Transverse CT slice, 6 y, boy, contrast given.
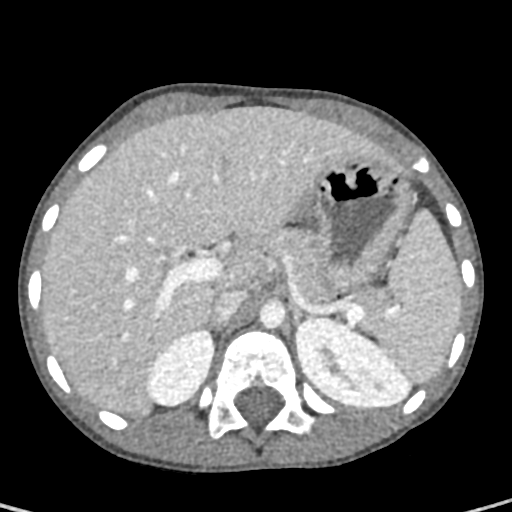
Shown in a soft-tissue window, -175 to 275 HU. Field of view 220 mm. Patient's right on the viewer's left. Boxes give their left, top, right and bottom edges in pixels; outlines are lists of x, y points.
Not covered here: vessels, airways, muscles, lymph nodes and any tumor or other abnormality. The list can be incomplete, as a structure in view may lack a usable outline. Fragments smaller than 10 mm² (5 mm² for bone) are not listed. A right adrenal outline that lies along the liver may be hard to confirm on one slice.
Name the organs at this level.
Vertebral canal, liver, spleen, stomach, pancreas, right adrenal, left adrenal, right kidney and left kidney.
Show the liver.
Outline (248, 107) (291, 110) (339, 125) (381, 148) (412, 177) (360, 157) (345, 157) (328, 164) (308, 183) (270, 234) (253, 275) (238, 288) (219, 293) (211, 316) (204, 323) (177, 335) (157, 353) (144, 384) (152, 404) (150, 411) (134, 415) (92, 403) (75, 389) (60, 366) (50, 347) (44, 321) (44, 263) (52, 233) (65, 204) (118, 145) (141, 130) (175, 117).
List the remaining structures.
- Vertebral canal: left=235, top=387, right=279, bottom=423
- Spleen: outline (420, 208) (431, 213) (445, 238) (457, 269) (460, 295) (457, 322) (447, 354) (432, 377) (417, 382) (381, 346) (376, 330) (400, 310) (400, 302) (390, 288) (389, 272)
- Stomach: outline (347, 158) (365, 160) (402, 176) (411, 188) (413, 206) (376, 276) (351, 289) (332, 291) (326, 287) (322, 276) (317, 219) (312, 215) (291, 221) (288, 216) (325, 169)
- Pancreas: outline (283, 228) (298, 228) (312, 232) (315, 235) (321, 281) (324, 288) (334, 295) (333, 298) (322, 302) (312, 302) (305, 300) (300, 295) (291, 258) (287, 254) (277, 254) (270, 246) (273, 236); outline (367, 287) (386, 287) (392, 294) (395, 301) (393, 305) (389, 306) (385, 310) (383, 318) (375, 327) (373, 334) (371, 335) (364, 332) (360, 327) (359, 323) (364, 316) (365, 311) (354, 300) (358, 294) (364, 288)
- Right adrenal: left=206, top=319, right=222, bottom=336
- Left adrenal: left=291, top=304, right=310, bottom=325
- Right kidney: outline (198, 330) (208, 332) (214, 345) (205, 379) (197, 391) (185, 401) (174, 405) (156, 403) (150, 398) (147, 391) (148, 377) (156, 358) (173, 340) (183, 334)
- Left kidney: outline (318, 317) (335, 321) (377, 345) (409, 379) (411, 389) (406, 397) (391, 405) (364, 407) (339, 402) (320, 391) (305, 374) (296, 346) (300, 324)
- Bone: left=28, top=271, right=41, bottom=308; left=42, top=204, right=58, bottom=231; left=47, top=356, right=70, bottom=392; left=78, top=145, right=106, bottom=171; left=99, top=411, right=126, bottom=429; outline (254, 331) (270, 334) (284, 345) (295, 373) (294, 387) (300, 407) (313, 418) (313, 422) (308, 431) (301, 433) (266, 429) (286, 401) (274, 387) (264, 382) (258, 372) (249, 385) (233, 398) (234, 406) (247, 424) (229, 429) (215, 438) (209, 429) (212, 404) (201, 406) (201, 395) (208, 387) (212, 397) (215, 396) (216, 380) (228, 346) (241, 335); left=303, top=383, right=334, bottom=413; left=403, top=390, right=425, bottom=413; left=413, top=158, right=428, bottom=172; left=446, top=204, right=461, bottom=226; left=448, top=333, right=464, bottom=366; left=461, top=260, right=474, bottom=287
- Body surface (skin): outline (188, 82) (323, 90) (372, 105) (397, 119) (419, 138) (461, 196) (475, 230) (483, 269) (483, 302) (477, 335) (465, 370) (448, 399) (432, 416) (391, 444) (328, 469) (266, 469) (229, 475) (163, 471) (130, 463) (97, 445) (63, 414) (42, 385) (28, 354) (18, 306) (20, 259) (36, 207) (69, 156) (120, 105) (146, 90)